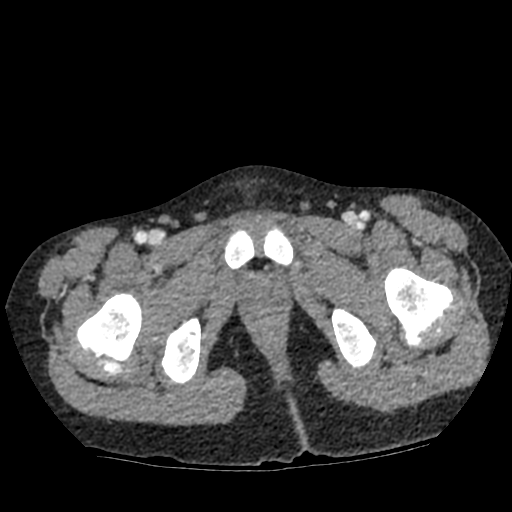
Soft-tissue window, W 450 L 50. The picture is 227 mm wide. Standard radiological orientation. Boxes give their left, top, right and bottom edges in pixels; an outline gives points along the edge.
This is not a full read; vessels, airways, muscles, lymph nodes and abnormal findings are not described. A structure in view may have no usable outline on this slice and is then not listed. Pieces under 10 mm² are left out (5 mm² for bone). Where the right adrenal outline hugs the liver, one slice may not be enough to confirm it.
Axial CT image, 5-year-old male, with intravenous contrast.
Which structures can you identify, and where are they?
[{"structure": "right proximal femur", "location": ["outline (119, 293) (129, 294) (138, 302) (142, 320) (129, 358) (123, 370) (116, 375) (107, 373) (99, 366) (92, 355) (79, 343) (76, 330) (110, 297)"]},
{"structure": "left proximal femur", "location": ["outline (395, 268) (406, 268) (453, 291) (455, 299) (453, 315) (445, 329) (428, 343) (419, 346) (407, 345) (404, 340) (403, 324) (386, 301) (385, 277)"]},
{"structure": "other bones", "location": ["left=162, top=319, right=200, bottom=382", "left=225, top=231, right=253, bottom=267", "left=264, top=229, right=292, bottom=264", "left=332, top=309, right=375, bottom=366"]},
{"structure": "skin surface", "location": ["outline (256, 165) (282, 168) (340, 185) (428, 190) (453, 198) (474, 212) (510, 253) (511, 260) (510, 302) (477, 382) (452, 418) (431, 437) (366, 455) (310, 456) (254, 466) (212, 466) (121, 455) (87, 444) (70, 430) (47, 402) (30, 375) (14, 337) (7, 313) (7, 299) (22, 265) (41, 244) (65, 230) (155, 206) (220, 173)"]}]